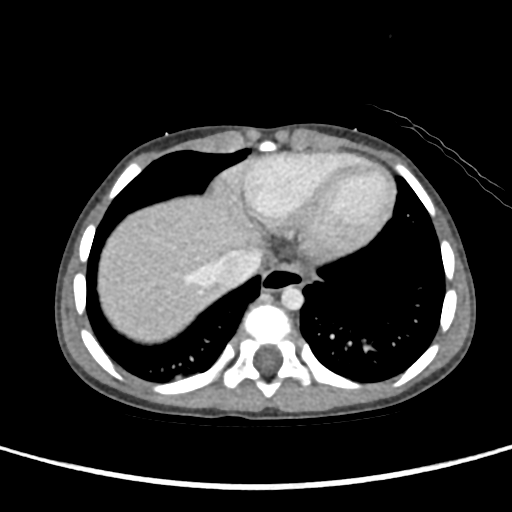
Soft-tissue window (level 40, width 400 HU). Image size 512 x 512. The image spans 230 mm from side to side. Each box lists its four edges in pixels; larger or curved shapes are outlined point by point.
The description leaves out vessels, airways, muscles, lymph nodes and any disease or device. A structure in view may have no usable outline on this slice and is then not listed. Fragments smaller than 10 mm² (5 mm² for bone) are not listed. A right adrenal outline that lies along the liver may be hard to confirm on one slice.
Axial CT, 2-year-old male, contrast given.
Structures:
Right lung: outline (182, 151) (203, 154) (243, 151) (244, 155) (217, 172) (202, 191) (189, 191) (148, 203) (130, 211) (115, 224) (103, 241) (95, 269) (95, 294) (100, 313) (111, 330) (124, 340) (142, 348) (154, 348) (177, 339) (215, 303) (250, 281) (253, 297) (246, 304) (232, 335) (206, 369) (194, 370) (181, 361) (175, 361) (167, 370) (161, 367) (156, 378) (147, 379) (121, 365) (96, 335) (86, 306) (88, 261) (96, 231) (114, 199) (154, 161)
Liver: outline (208, 195) (219, 198) (257, 244) (227, 251) (183, 276) (195, 284) (221, 283) (228, 289) (176, 333) (156, 341) (143, 341) (125, 334) (108, 318) (100, 300) (100, 261) (110, 236) (136, 212) (171, 200)
Heart: outline (310, 150) (354, 154) (379, 164) (393, 180) (395, 200) (388, 218) (360, 247) (328, 261) (306, 264) (284, 261) (269, 253) (229, 209) (218, 193) (215, 181) (226, 169) (257, 156)
Spinal canal: outline (264, 346) (275, 348) (280, 353) (281, 356) (279, 366) (270, 373) (260, 371) (254, 363) (255, 353) (258, 349)
Esophagus: outline (275, 268) (288, 268) (300, 272) (303, 276) (303, 283) (279, 291) (270, 291) (263, 289) (261, 286) (261, 282) (264, 275) (268, 271)
Left lung: outline (399, 178) (406, 182) (422, 204) (435, 232) (443, 268) (443, 299) (435, 333) (419, 356) (389, 377) (366, 381) (330, 369) (315, 355) (300, 326) (301, 311) (307, 301) (304, 290) (317, 282) (324, 284) (335, 270) (349, 263) (378, 236) (394, 215) with a hole (361, 337) (371, 341) (377, 350) (364, 354) (359, 343)
Skeleton: left=73, top=274, right=85, bottom=313; left=79, top=225, right=94, bottom=261; outline (83, 330) (85, 330) (92, 336) (110, 361) (115, 372) (121, 378) (112, 375) (93, 357) (82, 339) (81, 333); left=110, top=164, right=140, bottom=197; outline (229, 344) (233, 350) (233, 355) (224, 363) (214, 377) (205, 385) (193, 390) (175, 394) (164, 394) (155, 389) (157, 386) (170, 384) (206, 372) (220, 359) (226, 347); outline (265, 305) (279, 309) (287, 318) (289, 331) (282, 338) (294, 345) (295, 357) (307, 371) (309, 383) (304, 384) (299, 377) (294, 376) (281, 378) (278, 375) (283, 363) (281, 350) (275, 343) (262, 343) (252, 357) (252, 365) (258, 376) (255, 379) (244, 377) (234, 387) (225, 384) (224, 375) (237, 362) (240, 356) (241, 343) (247, 339) (255, 339) (245, 326) (248, 314) (253, 309); left=257, top=382, right=279, bottom=396; left=260, top=142, right=275, bottom=150; outline (304, 344) (308, 346) (313, 356) (321, 365) (334, 374) (356, 384) (358, 387) (344, 388) (318, 381) (302, 357) (302, 350); outline (432, 346) (437, 346) (437, 351) (431, 361) (421, 371) (410, 379) (400, 385) (395, 385) (407, 370); outline (398, 165) (404, 167) (419, 183) (433, 206) (433, 214) (427, 209) (416, 192) (397, 169) (396, 167); left=441, top=241, right=454, bottom=278; left=441, top=290, right=456, bottom=330
Outer skin contour: outline (301, 123) (351, 128) (389, 143) (411, 161) (443, 204) (461, 242) (475, 295) (473, 334) (459, 362) (439, 381) (400, 403) (362, 413) (311, 419) (254, 421) (160, 414) (120, 403) (86, 383) (68, 363) (58, 340) (56, 281) (74, 226) (110, 173) (140, 146) (183, 130) (205, 126) (269, 127)